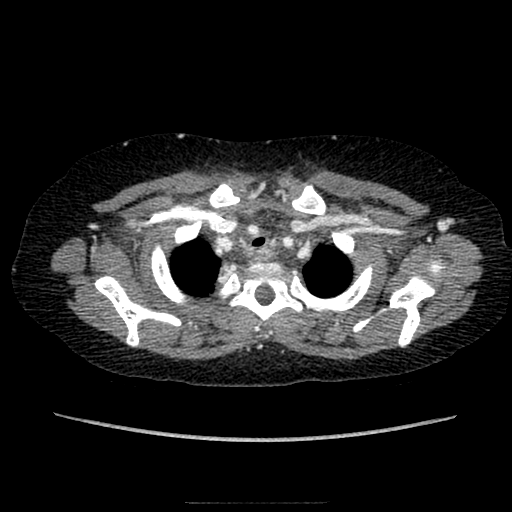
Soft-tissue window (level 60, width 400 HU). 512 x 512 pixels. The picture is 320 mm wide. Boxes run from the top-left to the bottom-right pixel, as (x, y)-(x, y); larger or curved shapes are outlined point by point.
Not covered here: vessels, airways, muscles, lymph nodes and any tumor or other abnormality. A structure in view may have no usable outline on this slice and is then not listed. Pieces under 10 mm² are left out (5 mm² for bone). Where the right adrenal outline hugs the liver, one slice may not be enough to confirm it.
Axial CT, girl, 7 years old, with intravenous contrast.
Outlined structures:
| Structure | Location |
|---|---|
| Spinal canal | (255, 285)-(274, 303) |
| Right lung | (171, 239)-(219, 295) |
| Left lung | (303, 246)-(351, 297) |
| Esophagus | (249, 248)-(275, 260) |
| Bones | outline (105, 276) (113, 278) (123, 289) (132, 303) (151, 312) (169, 314) (177, 318) (181, 323) (176, 326) (162, 320) (147, 317) (144, 318) (136, 325) (138, 334) (137, 344) (129, 344) (126, 340) (128, 336) (128, 328) (124, 320) (119, 315) (109, 298) (100, 292) (95, 286) (95, 282); outline (157, 248) (161, 250) (167, 263) (170, 277) (181, 296) (180, 301) (178, 302) (173, 301) (164, 294) (157, 284) (153, 275) (152, 256) (153, 252); (174, 223)-(201, 242); (209, 184)-(239, 208); (222, 274)-(239, 297); outline (276, 278) (286, 285) (287, 293) (289, 296) (301, 304) (302, 308) (299, 311) (287, 306) (274, 312) (266, 319) (262, 319) (255, 312) (245, 306) (230, 304) (232, 300) (243, 291) (243, 286) (247, 280) (261, 279) (260, 284) (254, 290) (254, 297) (260, 305) (269, 305) (275, 298) (275, 292) (268, 281); outline (368, 268) (371, 269) (370, 282) (365, 293) (352, 307) (345, 310) (340, 311) (326, 307) (308, 307) (301, 299) (293, 295) (290, 291) (290, 286) (295, 275) (299, 279) (302, 286) (311, 295) (320, 299) (332, 299) (348, 290) (358, 277); outline (307, 185) (310, 185) (323, 200) (325, 209) (321, 217) (318, 214) (299, 211) (292, 206) (292, 202) (302, 194) (304, 188); (333, 234)-(354, 252); (353, 320)-(368, 331); outline (414, 277) (417, 277) (425, 282) (433, 289) (434, 293) (420, 300) (416, 304) (415, 307) (420, 318) (419, 324) (412, 334) (409, 342) (401, 345) (398, 340) (403, 324) (407, 317) (407, 309) (403, 306) (391, 307) (390, 300) (396, 291) (404, 287) |
| Skin surface | outline (170, 132) (239, 141) (322, 134) (367, 135) (409, 144) (433, 155) (465, 184) (490, 200) (499, 213) (511, 246) (510, 297) (501, 317) (481, 337) (437, 363) (411, 373) (376, 379) (211, 388) (123, 377) (90, 364) (38, 324) (14, 293) (11, 271) (26, 218) (37, 199) (87, 154) (123, 140) |